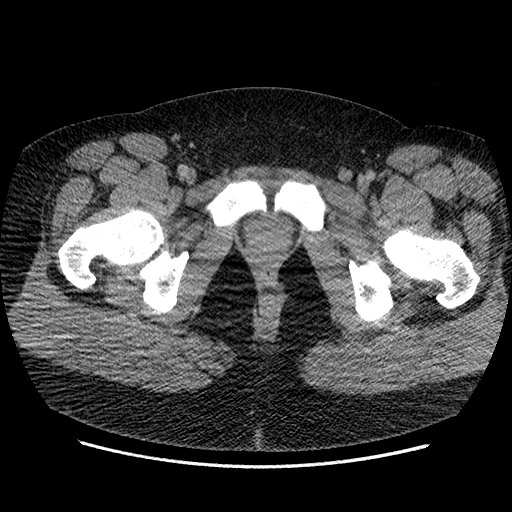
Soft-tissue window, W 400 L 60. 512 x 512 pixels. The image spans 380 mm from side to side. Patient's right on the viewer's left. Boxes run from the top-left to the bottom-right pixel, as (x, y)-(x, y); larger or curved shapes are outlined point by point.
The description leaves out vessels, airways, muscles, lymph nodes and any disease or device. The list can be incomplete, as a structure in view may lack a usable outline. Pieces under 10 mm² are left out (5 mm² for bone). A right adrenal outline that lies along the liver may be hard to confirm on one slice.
CT, axial slice, girl, 14 years old, with intravenous and oral contrast.
On this slice:
- Urinary bladder: outline (252, 216) (281, 216) (290, 221) (293, 224) (294, 230) (289, 245) (283, 249) (273, 252) (258, 252) (249, 248) (244, 240) (242, 222); 9.2 cm²
- Rectum: outline (264, 292) (271, 292) (275, 297) (277, 303) (276, 309) (270, 317) (263, 316) (258, 306) (258, 297); 2.2 cm²
- Right proximal femur: outline (133, 210) (146, 212) (157, 220) (163, 239) (156, 249) (144, 261) (123, 266) (99, 254) (88, 264) (96, 281) (85, 289) (72, 285) (60, 266) (58, 253) (62, 245) (78, 228) (106, 222); 25.8 cm²
- Left proximal femur: outline (404, 229) (421, 236) (449, 240) (462, 250) (479, 277) (475, 290) (467, 301) (452, 308) (443, 306) (436, 298) (446, 288) (441, 281) (413, 277) (391, 261) (384, 245) (394, 233); 22.9 cm²
- Other bones: outline (163, 250) (167, 251) (171, 258) (176, 258) (183, 252) (187, 252) (188, 258) (180, 278) (175, 304) (170, 311) (152, 313) (153, 308) (146, 303) (143, 298) (146, 281) (141, 278) (139, 274) (140, 271); outline (248, 180) (256, 182) (262, 190) (265, 197) (265, 210) (254, 209) (247, 211) (230, 225) (216, 225) (208, 206) (230, 183) (244, 182); outline (288, 181) (294, 181) (305, 185) (312, 184) (315, 186) (324, 205) (322, 217) (323, 224) (321, 229) (313, 231) (309, 230) (291, 212) (282, 208) (275, 210) (276, 194); outline (369, 260) (375, 260) (379, 268) (390, 279) (388, 289) (392, 301) (392, 306) (384, 315) (385, 318) (372, 321) (361, 318) (356, 311) (355, 295) (349, 271) (349, 264) (351, 261) (359, 267) (366, 265)
- Skin surface: outline (252, 86) (293, 88) (335, 96) (383, 112) (409, 126) (432, 125) (462, 130) (478, 137) (485, 145) (510, 218) (510, 294) (495, 345) (483, 372) (461, 407) (447, 419) (400, 437) (331, 451) (277, 455) (210, 453) (143, 443) (88, 427) (55, 411) (36, 386) (18, 349) (1, 293) (1, 218) (14, 173) (25, 149) (45, 134) (84, 120) (135, 112) (194, 94)